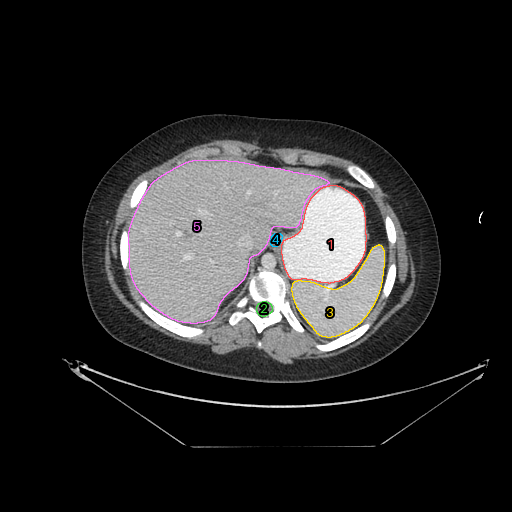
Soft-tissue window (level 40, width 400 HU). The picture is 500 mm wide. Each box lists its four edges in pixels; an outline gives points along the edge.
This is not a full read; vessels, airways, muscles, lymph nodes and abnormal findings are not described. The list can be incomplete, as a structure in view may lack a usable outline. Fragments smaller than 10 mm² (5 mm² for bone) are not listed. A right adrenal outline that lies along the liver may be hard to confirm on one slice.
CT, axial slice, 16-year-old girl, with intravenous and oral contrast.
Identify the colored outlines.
1: stomach
2: spinal canal
3: spleen
4: esophagus
5: liver
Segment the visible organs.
Liver: outline (192, 160) (238, 161) (310, 174) (329, 182) (310, 194) (296, 227) (274, 226) (271, 229) (265, 247) (249, 259) (244, 279) (223, 298) (210, 320) (197, 323) (177, 321) (152, 306) (136, 288) (128, 259) (129, 227) (146, 190) (161, 175)
Spinal canal: outline (262, 301) (266, 301) (270, 303) (272, 306) (272, 311) (265, 316) (259, 315) (256, 311) (257, 304)
Esophagus: outline (274, 233) (280, 233) (282, 235) (281, 241) (277, 246) (272, 246) (270, 244) (271, 236)
Stomach: outline (329, 185) (344, 188) (363, 207) (366, 234) (363, 257) (355, 269) (339, 281) (328, 283) (305, 278) (291, 279) (284, 268) (281, 244) (302, 227) (310, 198) (320, 188)
Spleen: outline (378, 244) (384, 250) (382, 282) (377, 298) (367, 315) (356, 326) (339, 335) (326, 337) (316, 333) (296, 307) (291, 291) (292, 283) (297, 280) (310, 281) (336, 289) (355, 276) (372, 247)
Skeleton: outline (124, 232) (127, 235) (128, 246) (127, 263) (125, 267) (122, 265) (120, 255) (120, 241) (122, 234); outline (143, 181) (146, 182) (145, 191) (139, 201) (134, 206) (131, 206) (131, 196) (137, 186); outline (143, 303) (160, 315) (184, 326) (201, 330) (201, 333) (195, 336) (185, 337) (166, 329) (156, 323) (143, 310) (141, 305); outline (262, 271) (273, 272) (283, 280) (285, 285) (285, 293) (283, 297) (284, 302) (289, 304) (292, 313) (303, 329) (302, 331) (299, 332) (295, 330) (281, 311) (279, 312) (281, 315) (279, 321) (266, 326) (260, 332) (258, 332) (254, 324) (245, 316) (242, 316) (233, 325) (230, 323) (229, 321) (233, 314) (237, 312) (243, 314) (250, 311) (250, 308) (252, 308) (261, 318) (268, 317) (274, 310) (273, 305) (266, 299) (263, 301) (255, 300) (250, 293) (250, 282) (253, 280) (258, 293) (263, 298) (266, 299) (269, 297) (263, 279) (259, 276); left=238, top=298, right=246, bottom=306; outline (366, 324) (368, 326) (367, 329) (353, 341) (335, 349) (327, 351) (318, 348) (319, 345) (328, 344) (340, 336) (349, 333); outline (350, 167) (353, 167) (352, 171) (354, 173) (356, 172) (356, 168) (360, 169) (372, 181) (373, 187) (368, 187) (364, 185) (354, 177) (349, 170); outline (392, 265) (395, 267) (395, 277) (391, 290) (386, 295) (383, 290) (389, 268); outline (388, 217) (391, 220) (396, 232) (396, 239) (393, 242) (389, 240) (386, 231) (385, 221)
Outer skin contour: outline (206, 114) (318, 120) (337, 124) (370, 138) (403, 167) (431, 213) (441, 266) (437, 293) (429, 314) (400, 347) (376, 363) (345, 375) (302, 383) (264, 383) (221, 377) (169, 363) (120, 342) (104, 329) (88, 301) (82, 272) (82, 229) (90, 198) (110, 167) (141, 140) (173, 122)